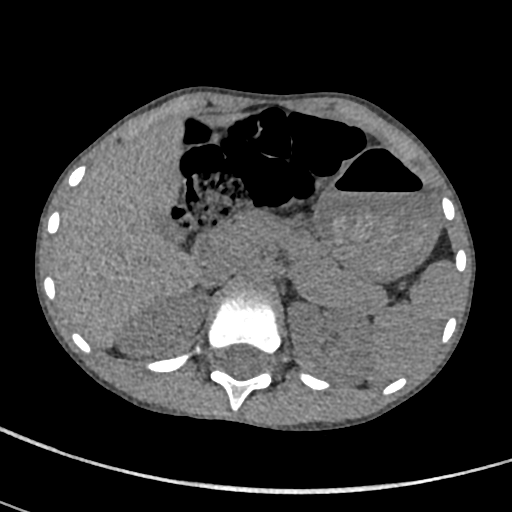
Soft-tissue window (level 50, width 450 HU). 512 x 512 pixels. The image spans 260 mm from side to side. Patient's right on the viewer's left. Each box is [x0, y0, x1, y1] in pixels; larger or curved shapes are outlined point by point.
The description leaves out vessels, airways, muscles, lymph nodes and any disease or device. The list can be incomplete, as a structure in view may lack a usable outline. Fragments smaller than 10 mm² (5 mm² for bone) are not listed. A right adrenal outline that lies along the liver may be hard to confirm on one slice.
Axial CT, male aged 8.
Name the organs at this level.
Spinal canal, liver, spleen, stomach, pancreas, duodenum, small intestine, large intestine, right kidney and left kidney.
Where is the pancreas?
Outline 260,212 314,240 360,281 383,288 388,303 367,315 312,301 294,285 282,251 275,243 262,247 243,265 232,266 222,249 223,234 242,218.
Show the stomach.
Outline 375,145 392,147 427,179 437,195 441,214 439,235 428,257 409,274 389,283 370,281 347,267 324,246 314,224 315,205 324,188 352,158.
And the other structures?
Spinal canal: [221, 343, 263, 378]
Liver: outline 177,116 181,117 181,125 175,149 169,209 166,214 155,213 149,223 163,242 189,255 197,285 166,293 148,302 118,328 108,348 96,347 71,322 56,289 54,252 64,214 78,184 103,156 153,126; [201, 113, 246, 124]
Spleen: outline 439,260 451,262 455,271 454,298 441,331 410,371 381,387 371,386 368,378 375,349 375,315 383,309 407,302 423,272
Duodenum: outline 236,215 240,215 241,217 229,226 221,234 219,239 219,248 221,253 225,261 233,270 233,274 225,283 218,287 205,287 201,284 196,272 192,257 192,246 199,235 215,232 223,228
Small intestine: outline 276,104 283,107 286,112 286,125 291,144 288,159 262,152 254,137 246,138 238,133 222,133 209,142 178,147 183,121 188,115 194,115 208,124 219,126 243,118 263,107
Large intestine: outline 288,109 357,124 365,129 370,143 350,157 302,207 293,212 276,214 261,208 247,209 218,229 197,232 193,236 183,232 170,214 178,152 189,146 214,142 223,134 231,134 247,140 253,138 261,153 288,161 292,154
Right kidney: outline 195,289 207,293 209,304 202,322 192,336 169,349 146,357 129,357 119,351 115,344 116,336 131,319 159,300
Left kidney: outline 295,301 313,304 324,312 355,314 370,324 373,329 373,345 369,370 363,383 354,386 337,384 299,365 288,321 288,307
Skeleton: [44, 278, 54, 296]; [48, 213, 59, 232]; [69, 167, 84, 185]; [73, 334, 89, 351]; [150, 356, 185, 371]; outline 237,299 261,304 271,310 279,337 279,343 274,350 265,351 247,342 231,343 220,347 211,343 210,330 218,311 224,303; outline 215,371 222,372 233,379 242,382 261,374 267,374 270,377 270,381 267,386 253,389 250,391 239,406 235,409 232,407 230,403 230,398 225,388 211,377 212,373; [302, 374, 326, 389]; [385, 379, 404, 393]; [442, 199, 453, 218]; [443, 319, 455, 340]; [456, 251, 465, 269]
Outer skin contour: outline 197,86 276,96 337,92 362,98 390,114 412,132 431,153 452,185 467,221 475,258 467,320 457,345 438,373 419,391 384,414 341,429 278,431 230,421 156,413 122,399 95,381 71,358 52,332 38,298 34,259 40,217 54,184 77,155 120,119 160,96